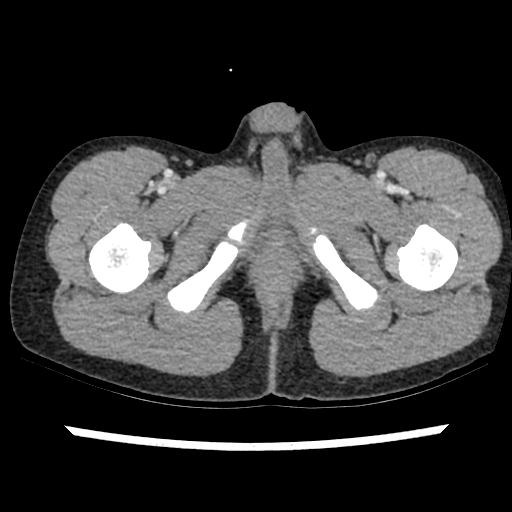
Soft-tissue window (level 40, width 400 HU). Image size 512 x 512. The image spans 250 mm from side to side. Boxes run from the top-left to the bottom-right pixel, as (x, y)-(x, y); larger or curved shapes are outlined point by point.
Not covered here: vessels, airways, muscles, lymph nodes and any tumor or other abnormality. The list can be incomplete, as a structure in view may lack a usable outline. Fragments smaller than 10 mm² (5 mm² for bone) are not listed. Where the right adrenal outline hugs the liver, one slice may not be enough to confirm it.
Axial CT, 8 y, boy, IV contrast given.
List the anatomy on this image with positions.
[{"structure": "right proximal femur", "location": ["outline (124, 221) (130, 224) (143, 240) (151, 242) (150, 268) (146, 279) (140, 286) (127, 293) (119, 293) (105, 288) (95, 279) (90, 271) (88, 255) (93, 245) (104, 234)"]},
{"structure": "left proximal femur", "location": ["outline (423, 223) (431, 225) (451, 241) (458, 253) (458, 260) (453, 273) (442, 286) (433, 291) (421, 291) (411, 287) (401, 279) (398, 269) (397, 250) (408, 242) (415, 229)"]},
{"structure": "other bones", "location": ["outline (223, 241) (237, 249) (237, 253) (231, 263) (215, 279) (194, 309) (188, 312) (175, 309) (168, 299) (168, 293) (183, 281) (202, 270) (208, 264) (218, 245)", "(228, 222)-(245, 241)", "outline (319, 235) (325, 236) (332, 244) (343, 263) (376, 291) (377, 297) (372, 305) (367, 308) (357, 309) (350, 303) (337, 280) (319, 260) (314, 251) (313, 245)"]},
{"structure": "skin surface", "location": ["outline (269, 103) (286, 104) (302, 112) (332, 146) (346, 147) (391, 136) (432, 136) (465, 146) (490, 166) (510, 211) (511, 271) (510, 301) (497, 337) (485, 355) (433, 382) (380, 397) (347, 401) (267, 398) (209, 403) (158, 397) (112, 385) (46, 360) (21, 343) (10, 316) (10, 287) (18, 243) (42, 184) (64, 156) (86, 142) (109, 136) (146, 136) (199, 150) (214, 150) (230, 139) (247, 114)"]}]